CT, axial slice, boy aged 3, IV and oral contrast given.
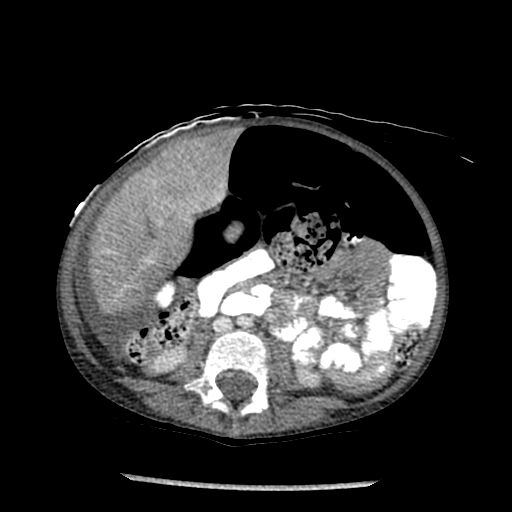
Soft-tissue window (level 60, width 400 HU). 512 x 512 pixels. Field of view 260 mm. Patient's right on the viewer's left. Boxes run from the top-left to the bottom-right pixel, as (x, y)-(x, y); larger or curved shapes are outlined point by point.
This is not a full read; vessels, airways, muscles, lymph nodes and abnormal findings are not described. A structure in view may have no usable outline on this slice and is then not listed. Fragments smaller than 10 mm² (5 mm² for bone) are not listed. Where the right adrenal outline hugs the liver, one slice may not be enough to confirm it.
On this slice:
[{"structure": "liver", "location": ["outline (239, 126) (244, 128) (229, 156) (228, 195) (215, 211) (227, 212) (238, 218) (243, 225) (241, 236) (235, 242) (227, 243) (222, 239) (222, 227) (198, 222) (186, 256) (150, 299) (129, 311) (103, 316) (96, 306) (90, 283) (89, 245) (95, 222) (105, 204) (138, 169) (173, 142)"], "area": "43.1 cm²"},
{"structure": "large intestine", "location": ["outline (261, 124) (286, 125) (324, 134) (381, 164) (396, 178) (416, 206) (431, 243) (429, 255) (396, 253) (368, 235) (355, 245) (347, 244) (318, 267) (290, 272) (276, 262) (261, 242) (256, 242) (199, 279) (195, 288) (197, 315) (183, 344) (161, 347) (143, 360) (131, 360) (123, 350) (123, 340) (171, 301) (178, 279) (176, 271) (189, 256) (201, 230) (204, 227) (217, 230) (220, 241) (226, 246) (236, 245) (244, 236) (243, 219) (222, 206) (230, 197) (230, 166) (236, 145) (248, 128)", "(392, 325)-(423, 371)"], "area": "68.0 cm²"},
{"structure": "right kidney", "location": ["(148, 347)-(188, 374)"], "area": "2.0 cm²"},
{"structure": "small intestine", "location": ["(156, 282)-(173, 305)", "outline (367, 238) (393, 254) (424, 259) (436, 274) (428, 328) (424, 330) (416, 323) (408, 323) (401, 329) (390, 351) (391, 372) (375, 389) (364, 392) (340, 389) (329, 382) (316, 364) (294, 364) (290, 357) (292, 342) (276, 339) (253, 313) (218, 313) (212, 317) (199, 314) (197, 288) (200, 281) (254, 250) (265, 250) (280, 270) (300, 275) (320, 268) (334, 256)"], "area": "55.0 cm²"},
{"structure": "left kidney", "location": ["(296, 366)-(321, 387)"], "area": "1.2 cm²"},
{"structure": "bones", "location": ["outline (237, 332) (256, 336) (265, 349) (262, 363) (266, 368) (265, 392) (268, 397) (266, 398) (267, 406) (260, 412) (243, 414) (241, 412) (252, 402) (252, 396) (258, 387) (256, 377) (241, 368) (222, 369) (214, 378) (215, 384) (222, 394) (218, 401) (226, 406) (227, 411) (213, 407) (210, 402) (204, 403) (198, 392) (185, 388) (192, 380) (199, 379) (204, 373) (208, 355) (216, 340) (227, 333)"]},
{"structure": "skin surface", "location": ["outline (272, 114) (299, 116) (364, 149) (404, 185) (422, 208) (443, 250) (449, 282) (445, 325) (431, 361) (413, 386) (385, 408) (350, 423) (282, 437) (219, 437) (154, 421) (120, 407) (98, 392) (79, 372) (60, 330) (56, 305) (57, 270) (76, 209) (138, 146) (171, 126) (197, 118)"]}]